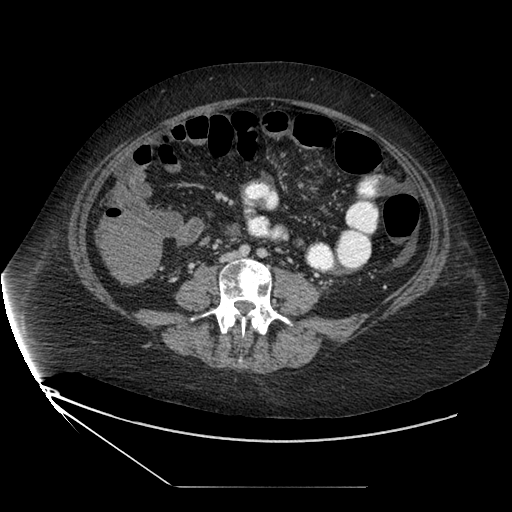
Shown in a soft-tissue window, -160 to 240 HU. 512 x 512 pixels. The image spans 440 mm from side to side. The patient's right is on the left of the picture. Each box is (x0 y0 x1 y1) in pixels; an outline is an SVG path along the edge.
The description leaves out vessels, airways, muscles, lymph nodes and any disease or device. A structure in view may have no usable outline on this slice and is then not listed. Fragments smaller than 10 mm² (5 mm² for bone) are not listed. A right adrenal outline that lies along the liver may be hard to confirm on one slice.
CT, axial slice, 16 y, boy, IV and oral contrast given.
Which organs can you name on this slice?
Large bowel and small bowel.
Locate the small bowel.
Outline M236 109L250 110L260 116L266 110L278 109L288 112L292 118L301 112H316L331 118L341 130H359L380 143L384 164L375 203L378 221L371 236V255L362 268L347 275H329L309 267L290 243L254 239L246 230L239 184L265 171L277 187L278 206L275 210L259 211L258 214L266 217L271 226L282 224L294 238H302L311 244L318 241L333 244L347 225L346 212L356 197L354 185L358 179L336 167L331 146L309 150L286 136L271 141L261 135L257 157L247 163L233 150L222 158H214L203 145L190 146L186 140L176 141L173 147L180 163L176 172L166 173L155 153L144 171L145 181L151 189L146 203L154 208L178 209L186 222L191 216L198 217L203 222L198 237L179 247L171 235H159L132 212L112 175L114 167L132 147L155 132L194 116L214 113L229 116Z; (226 220 242 240).
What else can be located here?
Large bowel: outline M116 188L131 215L162 242L157 269L150 278L136 285H124L111 274L100 258L95 243L94 231L104 208L105 196Z; (380 175 420 243)
Bone: outline M244 258L268 267L271 277L270 305L291 325L279 318H274L267 326L265 333H260L252 326L251 317L248 315L255 305L245 299L233 303L239 312L234 316L233 325L225 333L220 330L216 315L213 312L203 315L215 309L220 303L219 283L227 278L222 274L218 276L219 267L226 265L231 260Z; (241 318 246 335)
Body surface (skin): outline M272 60L321 66L368 84L403 108L437 145L457 177L509 289L499 333L486 364L476 373L408 403L344 419L299 421L206 413L123 391L77 373L39 382L14 337L1 297L0 275L66 166L113 112L154 84L205 66Z